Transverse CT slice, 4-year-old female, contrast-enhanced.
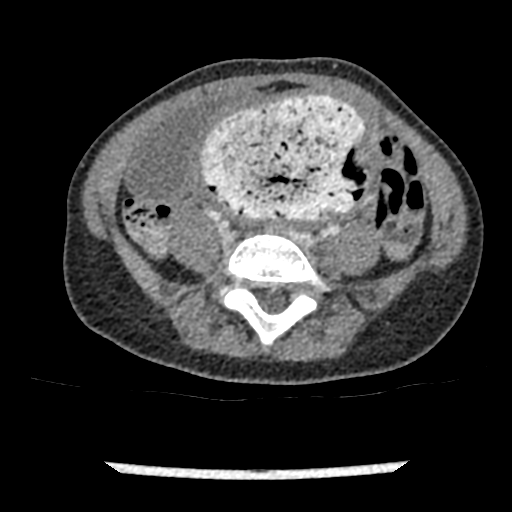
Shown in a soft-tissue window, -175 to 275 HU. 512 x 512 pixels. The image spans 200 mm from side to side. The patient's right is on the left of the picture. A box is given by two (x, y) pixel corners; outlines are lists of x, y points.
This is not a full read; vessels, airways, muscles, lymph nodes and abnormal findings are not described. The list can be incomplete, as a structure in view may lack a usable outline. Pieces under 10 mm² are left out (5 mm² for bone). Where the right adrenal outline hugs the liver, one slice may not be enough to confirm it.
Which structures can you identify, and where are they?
- Small bowel: outline (382, 130) (396, 133) (409, 143) (425, 190) (421, 234) (414, 251) (405, 260) (392, 259) (384, 253) (376, 239) (371, 219) (371, 205) (377, 186) (378, 134)
- Large bowel: outline (128, 197) (171, 206) (173, 216) (168, 234) (167, 254) (163, 259) (156, 260) (152, 258) (126, 230) (122, 218) (122, 205) (124, 199)
- Bladder: outline (237, 89) (254, 89) (260, 94) (223, 112) (207, 126) (195, 147) (191, 184) (182, 197) (173, 201) (152, 201) (130, 191) (125, 181) (128, 157) (136, 139) (150, 122) (189, 100)
- Rectum: outline (300, 89) (326, 90) (343, 95) (371, 117) (375, 129) (375, 169) (367, 196) (346, 218) (317, 227) (259, 225) (229, 215) (207, 196) (198, 179) (196, 155) (200, 140) (222, 115) (267, 96)
- Bone: outline (236, 285) (252, 294) (261, 309) (270, 315) (279, 314) (284, 311) (301, 294) (313, 299) (316, 306) (278, 335) (271, 343) (265, 344) (248, 320) (238, 310) (227, 307) (223, 302) (226, 294) (222, 294) (221, 291) (225, 288) (228, 291) (232, 290); outline (264, 234) (283, 237) (297, 246) (315, 273) (311, 279) (301, 282) (257, 282) (245, 277) (239, 279) (231, 273) (228, 270) (228, 262) (235, 249) (244, 240)
- Body surface (skin): outline (299, 57) (344, 60) (372, 73) (451, 149) (469, 175) (481, 209) (482, 252) (473, 289) (455, 323) (432, 348) (406, 365) (374, 375) (312, 385) (255, 385) (208, 379) (144, 359) (93, 331) (74, 310) (63, 271) (68, 192) (74, 172) (91, 144) (129, 108) (192, 70) (232, 59)